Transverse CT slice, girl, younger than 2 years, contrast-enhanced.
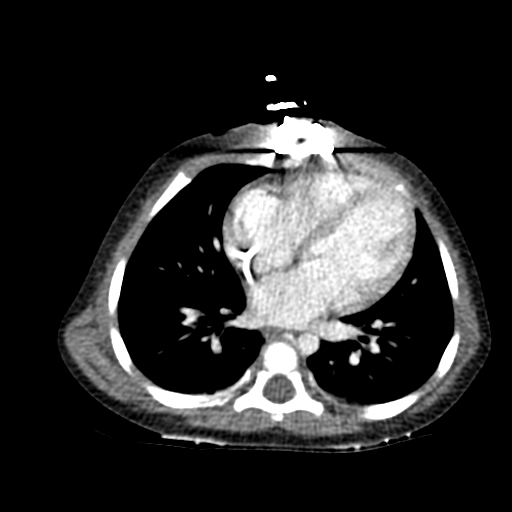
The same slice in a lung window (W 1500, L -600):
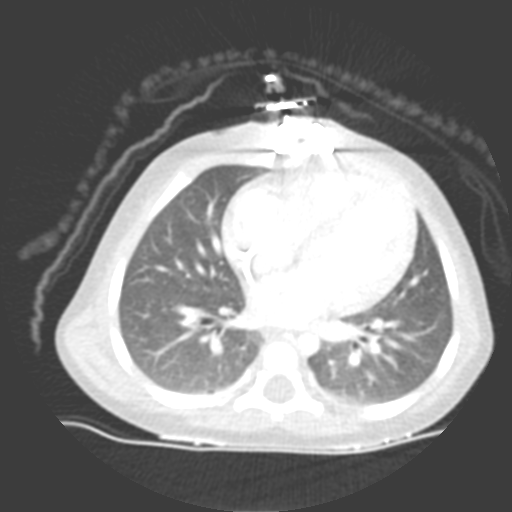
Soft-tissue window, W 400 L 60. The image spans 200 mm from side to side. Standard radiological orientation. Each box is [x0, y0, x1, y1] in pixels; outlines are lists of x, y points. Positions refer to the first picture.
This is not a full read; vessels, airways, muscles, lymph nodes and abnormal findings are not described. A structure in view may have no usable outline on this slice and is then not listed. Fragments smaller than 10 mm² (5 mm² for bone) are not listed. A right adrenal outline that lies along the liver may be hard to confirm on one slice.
Anatomy:
| Organ or tissue | Where |
|---|---|
| Spinal canal | [266, 378, 291, 401] |
| Right lung | outline 222,163 259,166 267,170 236,193 222,223 223,249 240,279 246,300 243,311 225,325 257,330 263,342 255,359 233,383 212,392 183,393 156,384 133,362 120,332 118,302 126,266 148,224 198,173 |
| Left lung | outline 420,219 437,249 451,304 451,334 437,364 418,386 383,401 322,386 308,364 308,359 320,349 335,345 344,347 345,360 351,368 357,367 365,354 377,356 382,353 379,341 398,323 379,317 356,323 350,318 369,310 401,279 414,255 |
| Heart | outline 310,170 361,172 391,182 404,194 411,208 413,243 398,278 370,304 329,320 289,322 265,312 249,295 226,253 224,223 235,196 249,183 273,174 |
| Esophagus | [260, 324, 286, 337] |
| Bones | [108, 260, 124, 313]; [111, 328, 130, 371]; outline 148,386 152,386 169,392 192,396 212,397 216,394 225,392 228,393 229,396 227,400 221,404 198,406 191,408 174,408 165,405 154,398 149,392 147,388; outline 180,174 187,180 187,182 165,203 165,205 159,211 159,213 155,213 150,217 149,213 152,207 159,201 170,185; outline 278,342 282,342 291,348 296,357 294,369 300,375 304,390 311,399 322,405 323,409 319,415 307,410 296,409 283,413 280,420 275,420 272,418 271,413 258,407 246,407 240,411 234,408 235,401 253,387 258,373 268,370 264,364 264,354 270,345 with a hole 277,372 285,374 296,389 295,396 283,404 272,403 261,394 266,380; outline 411,395 417,395 415,400 406,408 390,417 381,419 371,419 364,416 365,410 371,406 392,402; [438, 334, 459, 376]; [440, 242, 457, 298] |
| Skin surface | outline 291,118 316,118 358,132 404,155 433,182 465,238 481,282 492,333 491,349 483,367 460,399 437,420 407,441 369,451 318,454 219,450 194,438 159,435 118,416 90,396 69,373 58,352 56,333 120,205 148,166 180,142 199,134 247,123 267,129 |